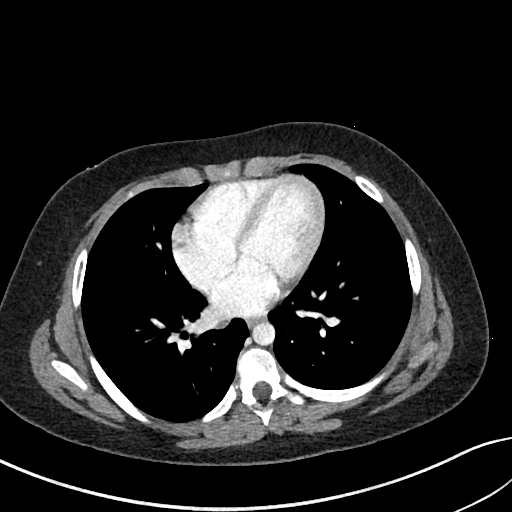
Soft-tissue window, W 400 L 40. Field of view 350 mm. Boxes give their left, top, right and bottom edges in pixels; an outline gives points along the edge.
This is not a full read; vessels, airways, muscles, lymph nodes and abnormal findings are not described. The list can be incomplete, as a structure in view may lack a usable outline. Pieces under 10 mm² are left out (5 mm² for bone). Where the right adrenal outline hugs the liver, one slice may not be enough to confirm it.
Pediatric CT, axial slice, girl, 10 years old, with contrast.
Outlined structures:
Spinal canal: outline (260, 381) (264, 381) (270, 385) (271, 392) (270, 395) (266, 398) (257, 398) (253, 393) (254, 385)
Right lung: outline (200, 185) (204, 189) (186, 205) (171, 226) (169, 242) (171, 257) (179, 273) (206, 303) (194, 319) (182, 314) (181, 325) (175, 328) (149, 315) (149, 321) (160, 331) (143, 342) (146, 344) (166, 333) (165, 342) (174, 344) (182, 358) (194, 340) (198, 341) (209, 330) (226, 328) (235, 318) (245, 323) (247, 336) (235, 358) (233, 378) (219, 402) (198, 417) (173, 421) (141, 409) (104, 370) (86, 334) (82, 290) (92, 247) (121, 206) (147, 190) with a hole (156, 239) (162, 243) (163, 253) (153, 243)
Left lung: outline (302, 164) (324, 166) (344, 176) (374, 200) (395, 227) (407, 263) (411, 306) (397, 346) (367, 380) (340, 389) (313, 387) (293, 377) (274, 352) (276, 328) (268, 317) (302, 283) (312, 268) (326, 231) (324, 196) (314, 181) (302, 171) (294, 170) with a hole (343, 279) (346, 285) (340, 290) (337, 285) with a hole (310, 288) (317, 293) (327, 289) (328, 294) (318, 302) (309, 295) with a hole (298, 307) (335, 315) (342, 321) (334, 328) (327, 327) (326, 336) (321, 338) (317, 332) (320, 320) (298, 318) (293, 312)
Heart: outline (283, 174) (306, 179) (321, 196) (324, 217) (318, 244) (296, 284) (278, 303) (253, 316) (225, 312) (214, 306) (177, 265) (172, 252) (174, 227) (211, 186)
Esophagus: left=250, top=316, right=266, bottom=325
Bones: outline (53, 361) (66, 364) (73, 369) (86, 385) (85, 389) (81, 388) (61, 374) (52, 364); outline (84, 250) (86, 253) (85, 270) (81, 285) (81, 294) (79, 302) (77, 305) (75, 305) (72, 298) (72, 282) (74, 267) (79, 255); outline (92, 358) (95, 360) (120, 392) (145, 418) (144, 421) (129, 414) (109, 395) (94, 372) (91, 362); outline (231, 386) (233, 386) (234, 388) (235, 397) (228, 409) (221, 415) (208, 421) (205, 421) (205, 416) (220, 403); outline (251, 349) (259, 349) (269, 353) (275, 363) (279, 376) (279, 384) (287, 393) (272, 399) (272, 387) (265, 380) (261, 379) (258, 380) (251, 389) (255, 402) (249, 405) (242, 401) (242, 391) (240, 388) (241, 375) (238, 369) (239, 361) (242, 356); left=255, top=410, right=271, bottom=425; outline (287, 375) (291, 379) (303, 386) (319, 390) (346, 390) (362, 386) (380, 377) (380, 379) (369, 390) (357, 397) (348, 400) (332, 402) (319, 400) (302, 393) (297, 388) (286, 382) (285, 380); left=290, top=396, right=302, bottom=403; outline (358, 176) (367, 180) (376, 188) (382, 198) (381, 201) (378, 201) (370, 196) (359, 186) (356, 181) (356, 177); outline (407, 241) (409, 241) (413, 246) (420, 267) (420, 286) (417, 292) (414, 290) (410, 278) (408, 260) (406, 256)
Skin surface: outline (284, 122) (325, 122) (370, 136) (407, 163) (446, 211) (473, 267) (489, 332) (483, 370) (466, 397) (431, 423) (367, 447) (278, 465) (234, 469) (178, 467) (107, 455) (51, 435) (2, 405) (1, 295) (30, 231) (53, 194) (76, 174) (130, 148) (227, 136)